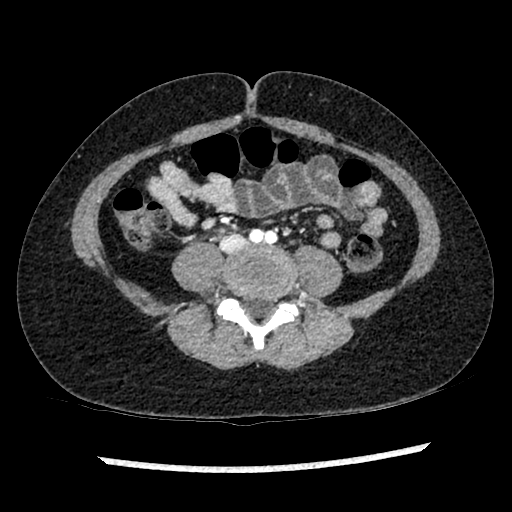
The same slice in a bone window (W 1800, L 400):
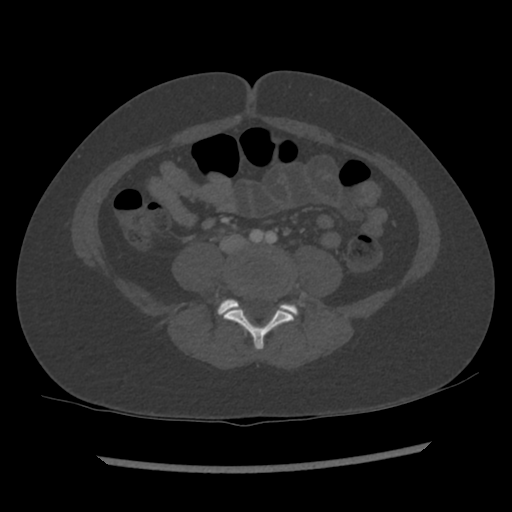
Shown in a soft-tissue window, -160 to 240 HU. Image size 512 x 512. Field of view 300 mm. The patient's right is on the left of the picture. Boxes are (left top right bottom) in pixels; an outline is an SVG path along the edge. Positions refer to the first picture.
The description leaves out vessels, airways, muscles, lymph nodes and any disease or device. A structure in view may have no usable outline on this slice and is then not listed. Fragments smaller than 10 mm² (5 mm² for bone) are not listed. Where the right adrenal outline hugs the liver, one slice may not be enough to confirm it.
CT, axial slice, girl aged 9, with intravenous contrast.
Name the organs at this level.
Small intestine and large intestine.
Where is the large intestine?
At (113 187 171 250); outline M258 125L268 127L277 137H288L294 140L300 150L298 157L288 164L275 162L260 169L242 160L233 178L217 173H210L205 177L200 174L189 152V147L194 141L215 132L237 134L246 127Z; (346 232 383 271).
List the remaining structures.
Small intestine: outline M320 153L329 154L338 165L350 157L360 158L370 165L372 177L380 186L376 205L388 214L379 237L362 230V220H349L330 204L309 202L256 218L217 212L212 203L180 195L184 205L199 216L193 226L186 227L173 218L163 201L144 187L148 177L160 174L158 165L165 161L173 162L201 185L206 184L207 178L213 174L234 184L239 179L259 181L277 163L283 166L298 162L304 164Z; (316 215 334 228); (319 231 341 248)
Bones: outline M225 299H233L237 301L248 320L253 325L260 327L265 325L270 320L275 311L279 308L280 304H294L298 313L294 316L292 321L284 322L271 329L263 337V347L261 349H256L254 346L253 338L248 331L245 332L237 322L224 319L217 312L219 305Z
Skin surface: outline M282 71L329 78L371 97L416 135L454 181L479 225L493 273L491 314L475 353L450 381L428 395L391 407L343 415L182 421L127 415L70 394L52 378L32 351L22 329L17 305L16 280L22 244L45 191L81 143L107 117L139 94L195 74L218 72L255 80Z